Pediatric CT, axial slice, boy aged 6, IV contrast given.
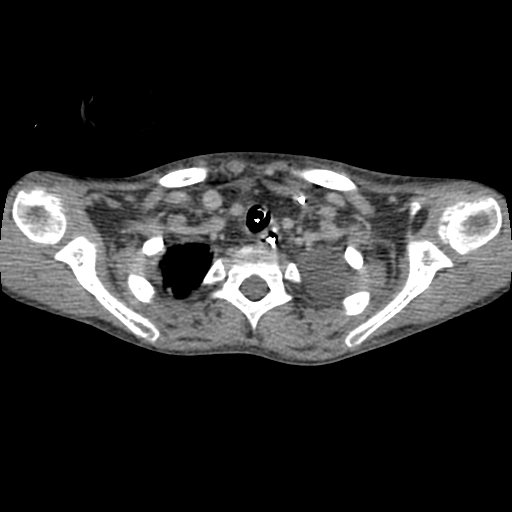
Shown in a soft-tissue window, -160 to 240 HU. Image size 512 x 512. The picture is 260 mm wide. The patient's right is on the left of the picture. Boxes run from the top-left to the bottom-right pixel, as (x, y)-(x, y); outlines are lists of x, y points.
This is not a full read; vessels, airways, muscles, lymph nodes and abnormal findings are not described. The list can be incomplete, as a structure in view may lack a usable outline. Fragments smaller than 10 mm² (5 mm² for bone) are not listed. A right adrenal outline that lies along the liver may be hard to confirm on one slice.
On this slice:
Right lung: outline (190, 243) (206, 245) (211, 254) (211, 260) (200, 283) (187, 295) (176, 297) (172, 289) (164, 285) (160, 263) (170, 247). Spinal canal: outline (250, 276) (259, 276) (266, 283) (265, 292) (261, 297) (257, 299) (251, 299) (247, 297) (242, 292) (241, 289) (242, 282). Esophagus at outline (272, 226) (278, 228) (283, 235) (283, 243) (280, 247) (276, 249) (261, 246) (256, 242) (256, 239) (264, 231). The skeleton is at outline (35, 190) (48, 192) (55, 196) (64, 211) (65, 228) (63, 234) (53, 243) (43, 243) (31, 239) (21, 230) (14, 219) (13, 208) (18, 195) (21, 192) (29, 193); outline (78, 237) (83, 237) (93, 245) (95, 249) (95, 275) (104, 289) (128, 309) (146, 319) (157, 331) (155, 339) (149, 341) (131, 330) (79, 282) (72, 268) (66, 262) (57, 258) (56, 255); outline (132, 275) (142, 277) (151, 286) (153, 291) (150, 298) (147, 301) (142, 301) (138, 299) (132, 292) (128, 283) (128, 280); (143, 237)-(162, 254); outline (187, 168) (201, 168) (204, 170) (205, 176) (200, 181) (176, 187) (166, 186) (161, 183) (161, 179) (167, 174); outline (217, 261) (221, 262) (226, 273) (236, 265) (275, 264) (282, 274) (281, 281) (288, 299) (268, 309) (255, 323) (252, 323) (238, 307) (217, 295) (227, 280) (226, 276) (211, 282) (205, 281) (206, 275) with a hole (253, 274) (263, 278) (268, 284) (270, 291) (261, 299) (255, 301) (249, 300) (238, 289) (241, 282); (284, 264)-(298, 280); outline (311, 170) (328, 170) (340, 174) (346, 177) (352, 183) (353, 187) (351, 189) (333, 189) (310, 181) (304, 176) (304, 174); outline (357, 292) (367, 293) (368, 301) (360, 312) (351, 315) (346, 311) (344, 301) (346, 298); (345, 247)-(361, 268); outline (423, 241) (434, 245) (450, 261) (450, 264) (439, 268) (424, 290) (413, 297) (399, 311) (379, 325) (358, 344) (349, 345) (347, 343) (348, 335) (377, 314) (403, 288) (410, 271) (409, 246) (413, 242); outline (490, 198) (495, 201) (499, 208) (501, 216) (499, 229) (490, 239) (481, 245) (463, 253) (457, 251) (439, 233) (440, 221) (445, 211) (461, 202) (476, 203). Outer skin contour: outline (231, 151) (313, 156) (382, 172) (466, 179) (489, 186) (502, 197) (510, 210) (510, 290) (486, 305) (393, 343) (320, 365) (289, 364) (248, 354) (176, 355) (153, 351) (85, 323) (31, 307) (1, 291) (1, 209) (12, 187) (25, 175) (36, 171) (55, 171) (93, 177) (126, 176) (191, 156).